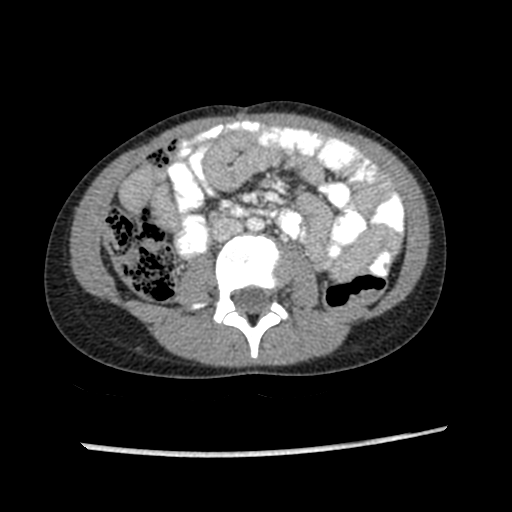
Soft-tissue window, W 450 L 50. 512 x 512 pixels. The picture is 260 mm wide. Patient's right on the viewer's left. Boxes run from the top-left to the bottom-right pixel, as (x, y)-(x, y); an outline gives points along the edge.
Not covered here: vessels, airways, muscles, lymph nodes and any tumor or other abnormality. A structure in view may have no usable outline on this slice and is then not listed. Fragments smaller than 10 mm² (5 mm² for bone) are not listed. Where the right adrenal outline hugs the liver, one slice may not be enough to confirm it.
Transverse CT slice, girl, 10 years old, with intravenous and oral contrast.
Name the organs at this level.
Large bowel and small bowel.
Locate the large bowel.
Outline (111, 203) (129, 216) (148, 206) (152, 221) (166, 231) (166, 240) (172, 245) (175, 256) (181, 263) (179, 295) (174, 303) (160, 304) (137, 296) (117, 273) (102, 240) (104, 220); outline (173, 138) (178, 138) (179, 143) (169, 162) (161, 167) (154, 167) (150, 165) (145, 159) (146, 155) (152, 150) (162, 146); (321, 271)-(388, 313).
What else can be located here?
Small bowel: outline (236, 121) (302, 128) (337, 138) (354, 146) (385, 173) (395, 186) (404, 211) (403, 241) (387, 275) (368, 269) (335, 280) (327, 270) (318, 271) (304, 248) (270, 218) (256, 214) (226, 214) (234, 205) (260, 208) (292, 206) (300, 193) (316, 191) (295, 173) (280, 167) (266, 169) (233, 190) (218, 191) (216, 197) (205, 197) (197, 211) (207, 221) (210, 242) (202, 255) (190, 260) (179, 256) (173, 234) (153, 220) (149, 205) (141, 205) (134, 213) (125, 208) (118, 190) (132, 172) (143, 165) (162, 169) (172, 161) (183, 138)
Bone: outline (244, 236) (262, 237) (271, 241) (278, 256) (271, 271) (272, 287) (249, 284) (229, 293) (235, 311) (252, 328) (271, 311) (274, 303) (283, 308) (287, 314) (261, 335) (255, 357) (251, 355) (248, 339) (240, 329) (214, 319) (220, 300) (216, 261) (231, 240)
Body surface (skin): outline (268, 101) (301, 102) (354, 120) (395, 144) (424, 174) (437, 198) (445, 231) (443, 283) (426, 323) (404, 345) (380, 359) (320, 375) (255, 374) (204, 379) (150, 376) (105, 365) (74, 347) (59, 331) (48, 309) (44, 265) (54, 222) (75, 186) (108, 153) (170, 116) (210, 105) (249, 105)